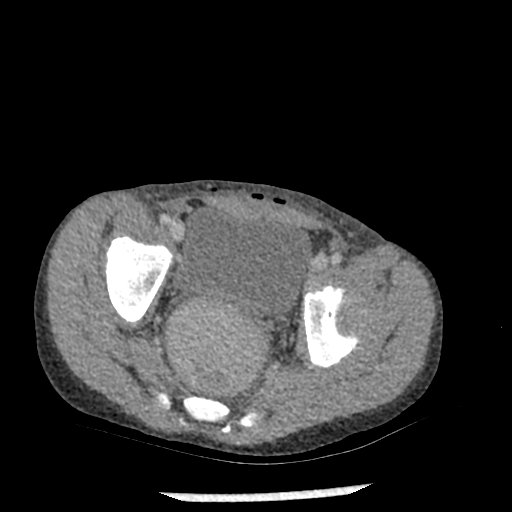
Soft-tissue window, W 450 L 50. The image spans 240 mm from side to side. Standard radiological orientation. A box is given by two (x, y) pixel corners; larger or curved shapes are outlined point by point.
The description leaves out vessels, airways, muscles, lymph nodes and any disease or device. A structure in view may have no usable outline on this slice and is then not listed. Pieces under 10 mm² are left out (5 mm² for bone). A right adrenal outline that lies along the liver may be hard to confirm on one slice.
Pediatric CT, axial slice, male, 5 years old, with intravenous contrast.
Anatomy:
Large intestine: (254, 312)-(271, 337)
Urinary bladder: outline (198, 208) (220, 210) (244, 219) (276, 221) (307, 233) (307, 259) (297, 295) (288, 309) (269, 312) (238, 299) (181, 289) (175, 285) (175, 274) (183, 256) (186, 222)
Rectum: outline (197, 296) (223, 298) (243, 306) (265, 332) (267, 354) (263, 366) (254, 380) (237, 393) (216, 395) (195, 390) (177, 376) (169, 362) (164, 341) (168, 318) (179, 304)
Skeleton: outline (124, 236) (144, 245) (162, 245) (171, 254) (162, 282) (143, 315) (134, 322) (126, 320) (117, 312) (111, 302) (106, 281) (108, 249) (112, 240); (159, 394)-(168, 404); (184, 397)-(228, 420); (241, 414)-(255, 426); outline (327, 286) (334, 289) (340, 288) (343, 291) (334, 316) (337, 332) (344, 337) (354, 337) (357, 341) (355, 346) (339, 361) (325, 367) (313, 363) (310, 359) (304, 324) (304, 302) (306, 294) (321, 291)
Outer skin contour: outline (192, 180) (228, 180) (307, 194) (351, 215) (415, 255) (436, 282) (443, 318) (439, 361) (419, 398) (378, 427) (319, 449) (280, 457) (234, 455) (159, 439) (88, 415) (69, 404) (48, 379) (35, 336) (36, 282) (50, 238) (74, 207) (96, 194)